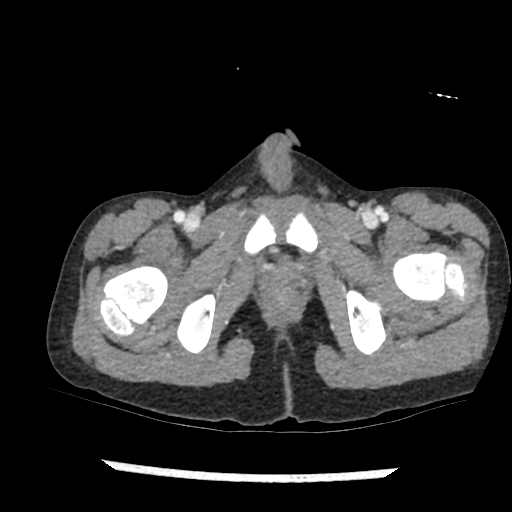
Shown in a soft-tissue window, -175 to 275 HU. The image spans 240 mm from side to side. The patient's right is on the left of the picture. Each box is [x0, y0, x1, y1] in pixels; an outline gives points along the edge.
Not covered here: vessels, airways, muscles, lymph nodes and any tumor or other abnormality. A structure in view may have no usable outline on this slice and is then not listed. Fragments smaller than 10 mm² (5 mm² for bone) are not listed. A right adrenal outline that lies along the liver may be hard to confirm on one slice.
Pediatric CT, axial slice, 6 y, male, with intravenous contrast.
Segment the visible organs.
The rectum is at [263, 288, 299, 313]. Prostate at [259, 257, 305, 288]. Right proximal femur: outline 141,266 153,266 163,272 167,280 165,297 161,305 143,323 137,323 133,327 129,335 115,333 106,325 101,311 104,287 115,276. Left proximal femur at outline 412,253 445,254 458,264 464,272 467,285 465,298 456,299 442,296 432,301 422,301 408,297 403,293 394,281 393,267 398,259. Other bones: [177, 294, 215, 353]; [244, 215, 276, 253]; [286, 213, 318, 251]; [345, 290, 385, 354]. The skin surface is at outline 277,134 290,137 310,157 356,186 374,190 408,186 451,188 469,194 489,210 510,245 510,301 491,353 474,385 450,399 356,422 283,422 245,426 153,413 81,389 64,379 48,352 47,324 64,257 83,220 104,202 126,194 197,192 214,182 266,138.